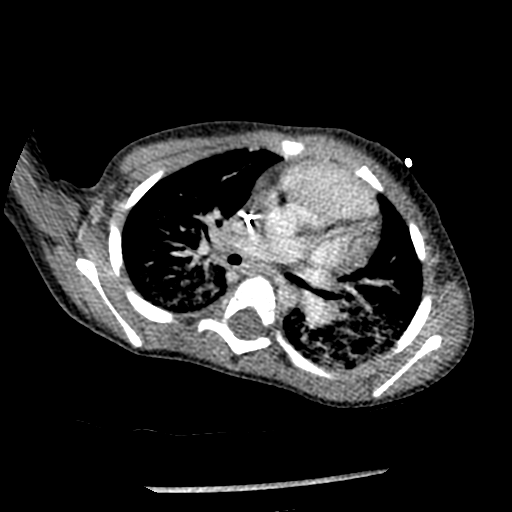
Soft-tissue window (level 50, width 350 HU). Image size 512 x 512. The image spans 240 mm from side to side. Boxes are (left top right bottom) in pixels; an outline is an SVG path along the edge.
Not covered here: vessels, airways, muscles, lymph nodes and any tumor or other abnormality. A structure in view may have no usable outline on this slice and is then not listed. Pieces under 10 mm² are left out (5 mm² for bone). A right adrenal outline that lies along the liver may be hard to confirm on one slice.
Pediatric CT, axial slice, 2-year-old female, IV and oral contrast given.
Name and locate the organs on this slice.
- Right lung: outline M238 146L265 147L281 160L247 205L209 235L211 246L217 252L234 253L241 259L227 275L225 293L206 309L193 313H173L151 303L134 289L124 271L121 229L127 212L169 172L202 156Z
- Esophagus: outline M251 261H259L272 266L275 271V275L270 277L262 274H251L239 283L230 286L228 284L226 274L231 269Z
- Vertebral canal: (231 308 262 339)
- Heart: outline M302 158H321L342 164L367 186L375 199L379 214L377 239L367 260L351 271L332 274L288 267L260 252L246 237L244 206L258 179L279 164Z
- Left lung: outline M380 195L392 202L408 226L423 269L421 300L405 330L386 351L350 368L327 356L307 357L285 338L282 320L294 308L303 313L311 328L329 324L340 315L341 303L336 297L340 288L339 278L360 266L376 243Z
- Bone: outline M79 258L88 260L94 264L96 271L98 273L97 277L99 284L106 299L118 315L135 332L141 342L140 345H135L130 341L123 326L104 301V299L95 286L77 268L76 262Z; (108 225 121 271); outline M159 170L161 173L158 179L134 203L125 206L124 205L133 191L140 184L154 175Z; outline M130 293L135 294L153 306L166 312L169 315V319L166 322H158L148 319L132 305L128 296Z; outline M209 319L220 324H223L240 340H256L259 338H266L269 341V343L265 347L241 353H236L216 331L208 328L199 331L198 330L200 322L202 320Z; outline M258 276L266 280L272 288L275 298V306L272 310L274 314L273 321L271 323L265 324L257 310L252 305H247L238 309L231 315L226 316V308L239 286L246 280Z; outline M279 336L287 345L317 369L320 370L322 373L320 374L306 370L297 365L289 353L278 341L277 338Z; (282 141 302 154); (356 166 381 189); outline M433 335H438L441 338L439 346L419 357L379 395H374V392L407 364L409 360L425 343L426 340Z; outline M425 299H428L430 302V309L425 322L411 342L401 350L396 351L400 345L399 341L411 323L419 306Z; (410 225 425 258)
- Body surface (skin): outline M219 120L340 128L377 142L404 160L439 213L464 271L472 299L473 332L469 345L445 376L429 387L392 403L359 408L331 407L276 387L190 363L133 353L88 329L60 306L6 214L10 185L24 153L34 149L55 175L69 182L86 184L93 181L121 149L135 140L177 126Z